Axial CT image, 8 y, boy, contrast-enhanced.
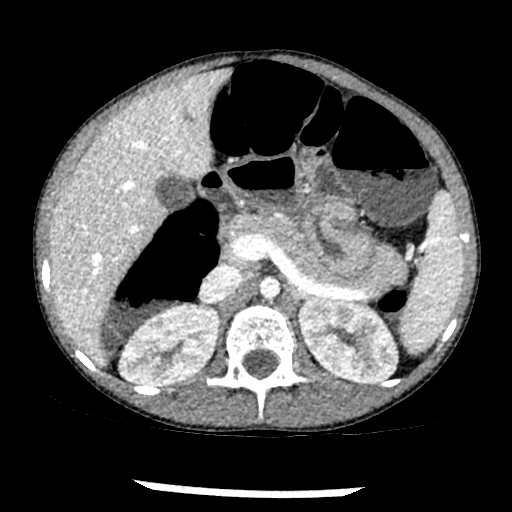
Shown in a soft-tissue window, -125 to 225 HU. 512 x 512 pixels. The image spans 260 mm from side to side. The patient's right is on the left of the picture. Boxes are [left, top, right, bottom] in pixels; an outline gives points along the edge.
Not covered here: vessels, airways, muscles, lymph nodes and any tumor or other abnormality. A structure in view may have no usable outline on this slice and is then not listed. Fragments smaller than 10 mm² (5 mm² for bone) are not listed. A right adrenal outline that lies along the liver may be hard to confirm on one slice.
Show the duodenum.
Outline 210,170 215,170 221,173 244,209 229,229 233,245 226,253 223,252 218,240 218,234 221,226 220,214 210,198 199,187 201,177.
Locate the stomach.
Outline 283,155 293,156 297,163 302,203 292,211 268,211 248,205 236,194 222,171 226,165 251,158; outline 325,200 337,200 351,206 355,210 358,227 371,238 371,252 368,260 350,275 340,274 325,264 311,248 304,232 302,222 306,210 311,205.
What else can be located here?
Spinal canal: outline 256,349 266,350 273,354 276,358 277,361 274,370 266,376 257,377 251,375 246,372 242,367 242,357 247,352
Liver: outline 227,67 231,68 213,94 208,111 206,131 212,154 210,164 197,177 162,170 151,183 151,193 165,214 120,276 103,309 97,345 105,364 100,365 71,337 58,310 50,258 50,227 58,200 90,144 122,112 164,87
Gallbladder: outline 166,172 179,174 183,176 192,187 192,197 184,206 180,208 165,207 156,199 154,195 153,185 157,176
Spleen: outline 441,190 448,193 453,207 461,248 461,283 455,304 434,341 423,351 410,353 401,340 401,322 424,256 430,206 434,196
Pancreas: outline 245,214 268,215 291,221 315,258 338,276 349,277 357,274 368,265 377,245 390,246 405,262 405,281 392,284 378,295 370,295 359,289 314,283 301,274 264,235 233,237 230,229
Small intestine: outline 301,149 324,151 328,165 337,181 351,198 350,200 334,197 312,201 310,186 302,173 300,166 298,152
Large intestine: outline 197,196 206,198 218,216 216,241 220,256 216,265 203,280 193,301 156,311 132,331 115,355 105,355 99,345 100,328 118,284 166,215 186,207; outline 257,58 278,60 309,70 345,93 361,94 380,102 400,118 419,142 438,179 424,216 407,227 393,227 376,220 342,184 323,146 309,148 297,144 282,153 260,156 227,156 218,152 208,131 214,99 239,63; outline 394,286 405,286 408,289 407,298 399,319 399,326 397,332 395,332 385,320 377,304 378,299
Left adrenal gland: [291, 291, 311, 304]
Right kidney: outline 183,304 210,308 218,315 215,346 209,359 192,375 168,385 145,385 125,379 118,365 133,333 153,316
Left kidney: outline 313,299 362,305 380,317 397,351 395,367 388,377 374,383 352,381 330,372 317,361 306,344 299,323 300,308
Bones: [41, 260, 50, 288]; [75, 350, 95, 370]; [134, 385, 158, 394]; outline 253,306 266,306 285,318 294,344 291,368 298,377 305,379 285,386 267,388 260,416 258,395 254,390 245,386 232,387 207,382 208,379 223,378 228,373 229,353 226,343 228,333 234,318 241,311 with a hole 249,349 272,349 280,357 280,364 268,377 258,380 252,377 240,362 243,354; [382, 379, 399, 386]; [442, 319, 456, 340]
Skin surface: outline 216,52 253,55 298,52 324,58 353,71 425,117 447,141 467,180 478,226 480,270 473,306 463,332 445,362 422,386 390,408 355,425 310,435 280,431 206,434 153,421 125,408 88,382 61,351 42,315 34,281 32,235 40,192 58,154 78,127 118,94 169,66